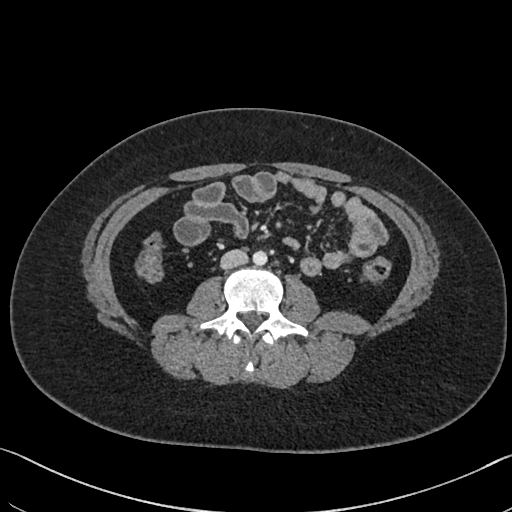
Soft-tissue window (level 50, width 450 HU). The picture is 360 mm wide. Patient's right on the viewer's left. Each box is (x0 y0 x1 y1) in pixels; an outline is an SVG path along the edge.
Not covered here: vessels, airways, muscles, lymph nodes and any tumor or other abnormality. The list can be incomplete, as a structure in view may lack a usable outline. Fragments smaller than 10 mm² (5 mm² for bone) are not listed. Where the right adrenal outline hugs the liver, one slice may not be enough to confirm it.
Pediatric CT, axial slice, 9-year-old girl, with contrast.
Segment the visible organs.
| Organ or tissue | Where |
|---|---|
| Small intestine | outline M214 181L222 182L226 186V192L221 201L233 205L236 211L247 219V236L239 239L234 234L235 226L233 223L211 219L209 221L211 232L202 242L192 247L182 245L174 235L173 225L175 221L185 215L183 205L192 200L191 192Z; outline M260 171L271 174L280 171L291 176L314 179L317 185L326 188V194L321 208L317 213L313 214L310 211L309 206H315V200L297 190L289 182L284 183L277 181L276 193L272 197L254 203L244 199L233 189L231 180L235 175L242 174L251 176Z; (283 236 301 250); outline M336 191L344 193L348 198L359 196L360 201L372 209L384 225L388 233V240L384 245H378L376 251L367 257L356 258L350 262L345 261L335 269H329L322 265L316 275L310 276L299 268L301 258L311 257L321 260L327 253H346L348 251L353 227L345 209L340 206L335 207L332 204L331 195Z |
| Large intestine | (135 230 164 284); (358 255 391 283) |
| Skeleton | outline M247 269L267 271L279 280L282 297L277 308L287 320L304 328L307 331L306 335L288 333L268 343L263 336L266 333L270 335L271 332L268 329L256 330L270 315L256 308L235 313V316L248 330L236 329L230 338L225 330L219 333L214 327H200L203 323L220 317L228 310L229 305L224 295L226 281L233 273Z; (246 362 253 371) |
| Outer skin contour | outline M222 108L305 112L362 126L412 154L465 203L497 253L509 306V331L500 368L487 391L466 413L437 431L400 443L333 453H274L158 443L121 435L74 415L32 382L14 348L10 296L18 259L38 219L77 174L115 144L165 120Z |